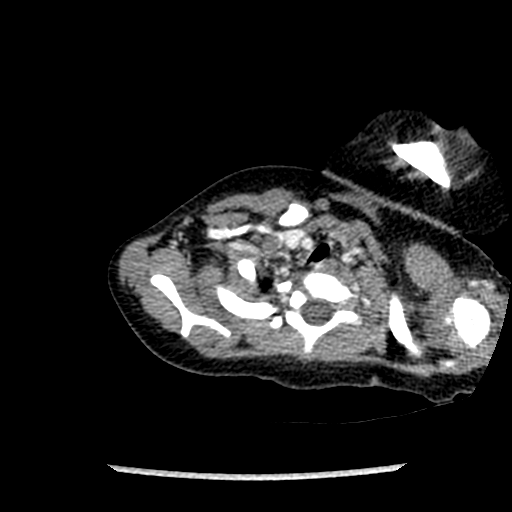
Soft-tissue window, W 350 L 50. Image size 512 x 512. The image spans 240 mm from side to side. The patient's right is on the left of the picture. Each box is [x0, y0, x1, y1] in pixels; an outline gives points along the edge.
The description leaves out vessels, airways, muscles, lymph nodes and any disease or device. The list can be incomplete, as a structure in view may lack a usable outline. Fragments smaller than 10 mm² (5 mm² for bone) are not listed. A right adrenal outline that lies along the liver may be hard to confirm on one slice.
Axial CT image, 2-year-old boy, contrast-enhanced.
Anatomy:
Spinal canal: [302, 299, 331, 325]
Esophagus: [314, 258, 337, 272]
Bones: outline 156,274 161,274 170,279 181,302 189,312 194,315 205,317 217,322 228,330 230,333 229,335 226,336 209,325 193,324 189,329 188,334 184,336 181,333 182,316 179,309 161,290 151,282 151,278; outline 220,288 234,293 244,301 253,303 265,302 275,310 267,317 262,319 239,316 227,310 223,306 218,294 218,290; [237, 260, 255, 282]; [270, 316, 281, 328]; [278, 281, 291, 292]; [279, 203, 306, 225]; outline 341,310 353,312 357,316 357,319 355,321 338,322 333,327 320,335 307,351 305,349 305,338 303,334 286,321 286,315 289,312 296,312 307,324 311,326 322,326 326,324 336,312; [289, 291, 305, 308]; [304, 272, 352, 301]; outline 394,300 396,300 401,305 402,313 411,338 410,340 415,346 417,352 414,352 404,343 399,341 393,334 388,324 390,306; outline 418,142 430,142 437,148 441,156 441,165 448,177 447,186 434,181 422,171 401,158 393,148 395,144 400,145; [452, 297, 489, 347]
Skin surface: outline 391,108 432,110 465,123 491,159 505,199 507,215 486,238 484,245 494,264 510,280 510,302 490,357 470,390 451,401 437,403 382,388 293,389 255,378 207,376 186,371 159,358 141,342 120,312 108,281 112,257 125,241 212,183 236,171 261,165 318,164 370,118